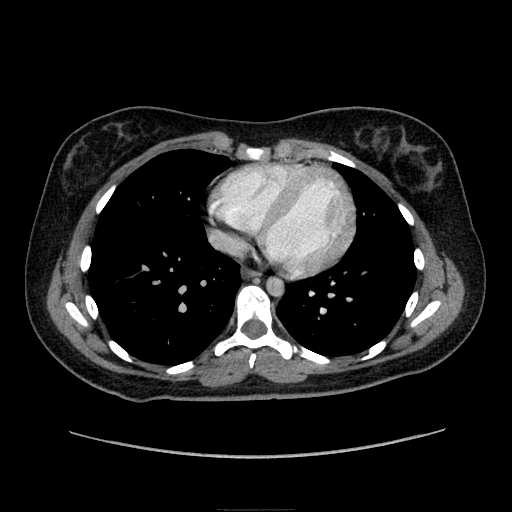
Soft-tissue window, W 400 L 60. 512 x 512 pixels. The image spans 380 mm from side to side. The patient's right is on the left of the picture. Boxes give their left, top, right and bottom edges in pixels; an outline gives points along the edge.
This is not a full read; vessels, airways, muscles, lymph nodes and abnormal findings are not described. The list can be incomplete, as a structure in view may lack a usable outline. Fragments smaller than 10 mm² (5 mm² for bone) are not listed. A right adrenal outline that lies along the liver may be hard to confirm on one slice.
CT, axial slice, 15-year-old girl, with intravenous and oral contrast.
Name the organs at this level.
Vertebral canal, right lung, left lung, heart, esophagus, right breast and left breast.
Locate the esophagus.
At left=259, top=275, right=266, bottom=286.
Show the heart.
Outline (242, 162) (318, 162) (333, 167) (341, 175) (353, 198) (356, 228) (337, 262) (307, 277) (279, 278) (246, 267) (211, 245) (201, 214) (204, 192) (221, 173).
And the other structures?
- Vertebral canal: left=242, top=320, right=266, bottom=338
- Right lung: outline (173, 150) (199, 150) (224, 156) (230, 162) (203, 189) (199, 199) (199, 217) (208, 244) (239, 266) (241, 282) (235, 292) (231, 314) (222, 329) (191, 359) (166, 365) (140, 359) (112, 337) (92, 295) (88, 272) (98, 219) (116, 189) (141, 166) with a hole (141, 263) (151, 271) (131, 279) (120, 279) (136, 272) with a hole (153, 279) (162, 282) (153, 286) (150, 283) with a hole (201, 279) (207, 282) (203, 288) (199, 284) with a hole (183, 283) (188, 289) (181, 296) (177, 289) with a hole (181, 301) (188, 307) (183, 314) (177, 311)
- Left lung: outline (337, 164) (364, 174) (397, 207) (409, 228) (413, 244) (415, 281) (403, 310) (386, 335) (355, 353) (329, 355) (300, 343) (280, 320) (276, 308) (289, 284) (311, 282) (316, 277) (324, 277) (331, 287) (336, 284) (330, 270) (354, 241) (358, 216) (352, 188) (335, 167) with a hole (310, 289) (316, 293) (312, 298) (307, 294) with a hole (329, 291) (336, 295) (333, 299) (326, 296) with a hole (347, 295) (354, 298) (349, 303) (344, 299) with a hole (321, 305) (328, 311) (318, 320) (318, 308)
- Right breast: outline (132, 107) (184, 112) (209, 119) (215, 127) (207, 132) (169, 137) (144, 149) (102, 182) (71, 229) (56, 232) (44, 227) (39, 220) (38, 209) (60, 145) (89, 122) (115, 110)
- Left breast: outline (338, 108) (393, 110) (437, 133) (449, 147) (455, 162) (467, 207) (464, 223) (454, 228) (431, 226) (372, 165) (337, 147) (304, 138) (303, 129) (314, 114)
- Bone: outline (68, 302) (72, 303) (76, 307) (84, 318) (87, 324) (86, 325) (81, 324) (71, 316) (66, 308) (66, 304); left=80, top=246, right=91, bottom=270; left=85, top=296, right=97, bottom=318; outline (112, 187) (114, 189) (111, 195) (103, 207) (98, 212) (96, 211) (97, 203) (103, 195); outline (112, 341) (126, 352) (130, 361) (123, 359) (112, 350) (109, 345) (109, 343); outline (186, 362) (190, 362) (192, 366) (184, 372) (173, 374) (167, 371) (174, 366); outline (248, 286) (260, 289) (269, 300) (271, 329) (276, 337) (287, 342) (291, 346) (291, 355) (289, 358) (286, 359) (275, 348) (269, 345) (253, 348) (241, 344) (233, 345) (220, 355) (215, 353) (216, 346) (220, 342) (229, 339) (238, 329) (237, 300) (240, 292) with a hole (254, 311) (268, 329) (267, 332) (259, 338) (250, 339) (239, 329) (241, 325) (252, 316); left=247, top=148, right=262, bottom=158; left=249, top=354, right=256, bottom=367; outline (303, 348) (323, 356) (327, 360) (327, 362) (323, 364) (318, 364) (314, 361) (303, 357); left=329, top=152, right=353, bottom=166; left=363, top=342, right=385, bottom=359; left=399, top=204, right=413, bottom=224; left=406, top=293, right=418, bottom=316; outline (434, 301) (438, 301) (440, 303) (436, 310) (431, 315) (413, 326) (411, 323) (430, 303); left=414, top=249, right=424, bottom=268
- Body surface (skin): outline (134, 106) (168, 108) (208, 118) (248, 122) (283, 120) (327, 108) (366, 106) (401, 112) (428, 125) (445, 141) (453, 155) (483, 253) (483, 305) (469, 335) (449, 356) (429, 369) (363, 389) (317, 397) (131, 401) (102, 391) (74, 375) (42, 344) (28, 316) (24, 272) (30, 234) (50, 166) (66, 138) (99, 116)